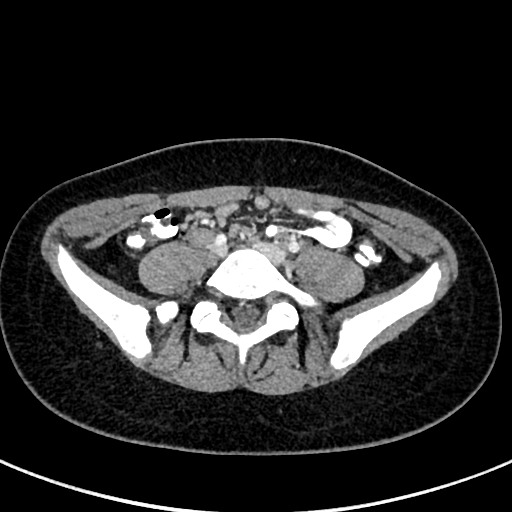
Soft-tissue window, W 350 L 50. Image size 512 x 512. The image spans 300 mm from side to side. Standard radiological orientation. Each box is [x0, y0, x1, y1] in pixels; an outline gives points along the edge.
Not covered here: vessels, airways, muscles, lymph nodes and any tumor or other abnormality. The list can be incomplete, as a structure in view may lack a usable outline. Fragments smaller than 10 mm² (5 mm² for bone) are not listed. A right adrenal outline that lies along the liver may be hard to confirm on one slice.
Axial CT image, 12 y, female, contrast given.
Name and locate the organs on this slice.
Large intestine: [120, 206, 179, 253]; [352, 232, 386, 269]
Small intestine: outline 229,201 239,202 240,207 239,209 225,218 225,224 222,227 219,225 217,221 214,210 221,204; [254, 195, 270, 210]; outline 292,208 325,210 341,216 349,222 351,227 351,238 345,245 332,248 324,245 314,237 302,233 284,231 267,236 265,233 266,229 271,225 301,230 310,228 315,223 308,217 292,212
Bones: outline 60,246 74,263 99,286 116,297 132,305 139,305 147,311 149,319 145,326 145,335 150,344 150,350 146,354 136,357 124,349 111,328 72,291 58,263; [156, 302, 177, 322]; outline 202,301 214,303 220,312 219,321 238,336 248,335 264,325 267,322 268,311 276,303 286,302 291,305 297,313 298,320 293,328 280,329 252,344 247,348 244,361 241,362 239,346 236,343 228,341 210,331 198,331 192,325 191,316 193,310; outline 245,249 252,249 263,254 288,283 308,294 314,303 310,305 301,303 289,293 278,290 272,290 258,297 235,297 207,283 230,254; outline 435,263 440,271 440,278 431,301 386,326 366,344 355,361 344,367 336,368 331,363 331,358 338,346 344,322 401,294
Skin surface: outline 219,138 293,138 340,148 434,194 470,223 485,246 495,271 501,304 501,338 489,375 459,409 420,433 378,447 304,455 216,455 139,445 98,435 59,417 30,392 1,344 0,333 1,250 22,215 37,198 70,178 167,146